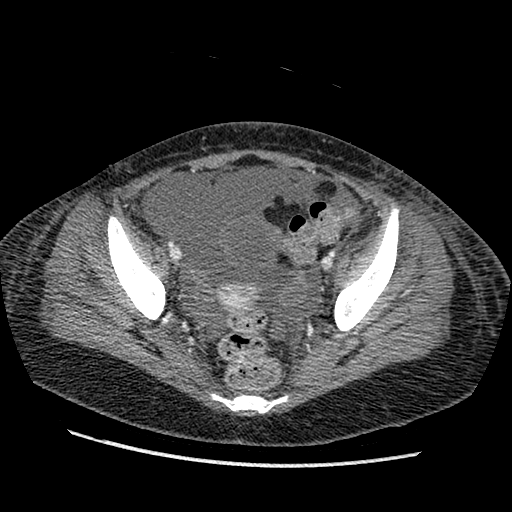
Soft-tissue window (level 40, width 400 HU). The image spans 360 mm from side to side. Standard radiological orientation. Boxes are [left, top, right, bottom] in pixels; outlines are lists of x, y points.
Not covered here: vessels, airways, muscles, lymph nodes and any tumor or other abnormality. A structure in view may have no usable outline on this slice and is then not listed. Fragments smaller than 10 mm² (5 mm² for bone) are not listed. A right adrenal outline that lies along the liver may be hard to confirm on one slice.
Axial CT image, girl aged 12, with intravenous contrast.
On this slice:
Large intestine: outline 313,200 342,202 347,209 347,215 339,237 332,243 319,245 316,249 315,259 311,264 297,265 292,263 279,247 276,230 287,222 291,214 304,213 308,204
Urinary bladder: outline 239,218 253,220 264,226 271,234 276,246 276,256 273,264 267,270 261,272 248,271 229,262 225,258 220,246 220,234 227,223
Rectum: outline 250,310 263,310 267,315 264,333 268,346 267,353 279,359 283,377 268,389 233,390 224,383 223,375 226,366 218,355 216,345 231,329 227,322 228,317 236,312
Skeleton: outline 111,217 120,223 132,245 132,249 150,271 158,277 164,287 163,309 155,319 146,317 134,305 119,283 109,253 108,224; outline 212,394 215,394 223,399 230,401 242,395 257,396 267,402 271,402 284,396 287,397 285,401 277,403 267,411 260,413 255,409 249,408 243,410 232,410 222,401 214,399; outline 395,209 397,210 398,239 396,259 390,278 365,315 353,327 348,330 341,330 334,317 337,297 347,285 360,278 359,275 363,273 362,271 369,267 381,244 391,212
Outer skin contour: outline 242,121 301,126 369,152 431,191 493,251 510,277 510,295 491,354 475,386 464,399 413,423 326,445 247,447 177,439 132,427 75,405 34,381 16,344 1,295 1,236 36,208 135,152 195,128